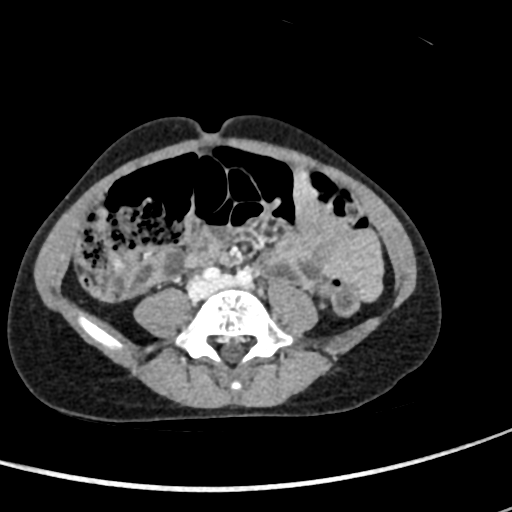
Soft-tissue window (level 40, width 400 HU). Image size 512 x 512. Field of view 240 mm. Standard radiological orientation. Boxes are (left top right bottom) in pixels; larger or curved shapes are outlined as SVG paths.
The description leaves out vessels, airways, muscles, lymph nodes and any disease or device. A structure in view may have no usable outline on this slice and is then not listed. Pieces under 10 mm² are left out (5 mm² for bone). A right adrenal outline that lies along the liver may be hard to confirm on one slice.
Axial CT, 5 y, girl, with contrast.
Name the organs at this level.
Large bowel and small bowel.
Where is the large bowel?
Outline M188 151L196 152L198 158L188 239L178 245L143 251L138 261L114 271L107 281V288L117 297L114 302L92 297L78 280L73 265L74 245L84 218L106 188L119 177Z; (331 278 359 317).
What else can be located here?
- Small bowel: outline M216 144L246 148L298 162L346 186L364 207L379 238L383 264L380 296L372 303L363 301L358 288L338 275L329 278L328 297H316L282 279L264 278L258 270L257 258L264 249L276 243L284 231L273 217L265 215L242 227L214 264L192 269L136 297L120 301L109 287L116 272L160 250L176 248L189 241L199 156Z
- Bone: (81 318 118 346); outline M224 290H240L255 297L274 324L288 335L291 341L267 357L254 356L246 359V355L257 342L253 335L227 337L213 333L206 338V342L216 353L217 359L203 355L193 357L177 339L188 328L207 300Z
- Body surface (skin): outline M247 114L279 118L315 136L386 191L411 219L433 263L441 303L439 331L427 357L379 397L357 408L330 415L104 424L70 417L45 405L21 379L6 338V319L18 269L39 227L96 159L132 129L165 117H182L205 126H217Z